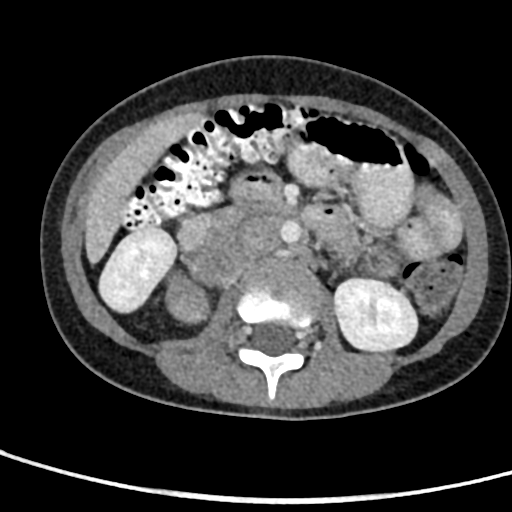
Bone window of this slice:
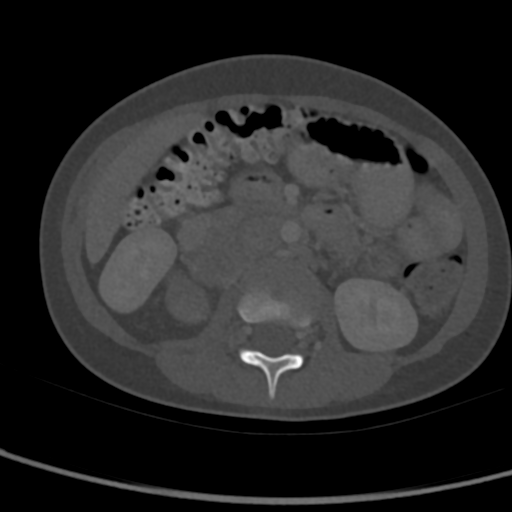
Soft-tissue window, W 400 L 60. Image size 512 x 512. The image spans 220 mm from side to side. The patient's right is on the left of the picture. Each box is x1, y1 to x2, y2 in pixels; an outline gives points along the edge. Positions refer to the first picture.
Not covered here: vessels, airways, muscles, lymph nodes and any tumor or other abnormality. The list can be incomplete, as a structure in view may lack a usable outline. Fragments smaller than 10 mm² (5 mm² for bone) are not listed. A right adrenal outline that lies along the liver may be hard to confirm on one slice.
Pediatric CT, axial slice, 6-year-old girl, contrast given.
Outlined structures:
Spinal canal at x1=253 y1=324 x2=293 y2=353. Liver at outline [189, 112, 197, 112, 200, 116, 136, 181, 109, 243, 101, 256, 91, 262, 85, 243, 86, 214, 100, 177, 111, 162, 141, 134, 165, 120]. Duodenum at outline [254, 170, 270, 172, 279, 178, 281, 181, 282, 200, 293, 208, 292, 212, 282, 211, 276, 206, 259, 199, 234, 197, 231, 195, 229, 192, 229, 186, 232, 180, 240, 174]. Small intestine at outline [325, 114, 379, 128, 396, 142, 413, 178, 418, 183, 430, 183, 456, 206, 462, 234, 455, 248, 408, 260, 391, 277, 375, 275, 361, 261, 340, 259, 329, 251, 301, 218, 301, 212, 308, 204, 338, 204, 361, 238, 370, 245, 378, 238, 394, 239, 397, 231, 365, 219, 346, 183, 316, 187, 301, 182, 293, 175, 287, 160, 292, 135, 306, 121]. Large intestine: outline [267, 102, 309, 106, 320, 113, 292, 130, 287, 151, 275, 163, 264, 159, 233, 161, 221, 183, 223, 197, 216, 204, 194, 207, 161, 223, 137, 229, 124, 225, 124, 213, 134, 189, 149, 180, 174, 143, 219, 108]; x1=402 y1=140 x2=431 y2=178; outline [454, 252, 461, 254, 464, 258, 465, 264, 461, 280, 444, 317, 436, 323, 430, 323, 417, 311, 402, 276, 402, 268, 408, 262]. Right kidney at outline [146, 228, 157, 228, 167, 233, 174, 242, 175, 255, 165, 273, 141, 303, 128, 311, 118, 311, 109, 306, 100, 293, 102, 273, 118, 244, 129, 234]. Left kidney at outline [356, 277, 383, 282, 408, 300, 417, 318, 415, 335, 408, 343, 388, 351, 368, 351, 355, 347, 344, 336, 336, 317, 334, 295, 341, 283]. Bones: outline [253, 292, 263, 292, 274, 300, 286, 303, 290, 307, 291, 314, 294, 318, 299, 319, 307, 316, 309, 318, 308, 324, 305, 326, 300, 326, 289, 319, 281, 318, 267, 319, 262, 321, 246, 321, 240, 315, 238, 308, 242, 299, 246, 295]; outline [244, 349, 256, 350, 271, 357, 277, 357, 284, 354, 299, 354, 302, 357, 303, 361, 299, 367, 295, 369, 289, 369, 279, 376, 275, 387, 275, 392, 273, 396, 270, 396, 268, 392, 267, 379, 262, 369, 255, 365, 248, 364, 241, 359, 240, 352]. Skin surface: outline [262, 54, 300, 56, 328, 62, 395, 88, 446, 125, 485, 175, 510, 227, 510, 317, 484, 359, 453, 385, 406, 405, 335, 419, 292, 421, 220, 415, 164, 405, 112, 385, 86, 367, 59, 334, 43, 288, 40, 228, 48, 189, 72, 145, 103, 113, 158, 80, 201, 64].